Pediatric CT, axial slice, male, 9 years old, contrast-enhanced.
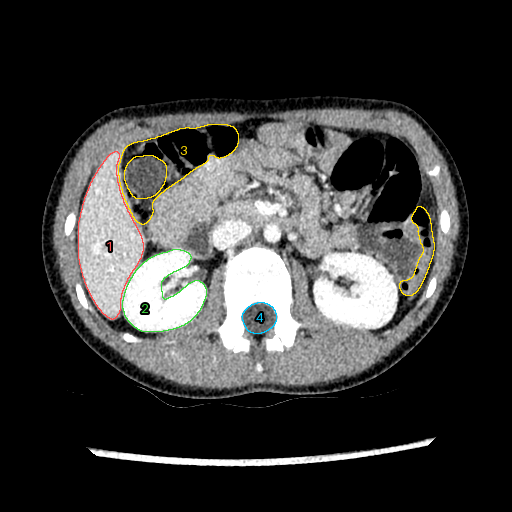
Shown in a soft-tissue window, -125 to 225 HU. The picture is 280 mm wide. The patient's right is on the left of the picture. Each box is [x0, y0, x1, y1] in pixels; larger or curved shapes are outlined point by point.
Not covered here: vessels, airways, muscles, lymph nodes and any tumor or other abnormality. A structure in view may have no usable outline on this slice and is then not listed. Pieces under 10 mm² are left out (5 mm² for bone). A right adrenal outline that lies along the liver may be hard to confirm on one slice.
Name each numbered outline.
1: liver
2: right kidney
3: large bowel
4: vertebral canal
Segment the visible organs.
[{"structure": "vertebral canal", "location": ["[241, 302, 276, 333]"]},
{"structure": "liver", "location": ["outline 114,151 119,153 116,165 119,189 141,235 143,251 122,291 119,313 111,319 97,307 84,282 78,259 78,221 92,178"]},
{"structure": "gallbladder", "location": ["[126, 157, 164, 196]"]},
{"structure": "pancreas", "location": ["[221, 200, 257, 215]"]},
{"structure": "duodenum", "location": ["outline 216,210 219,210 219,213 225,217 225,219 220,222 211,233 213,255 205,259 197,259 192,256 192,253 190,251 179,247 177,245 177,242 192,223", "[243, 216, 289, 228]"]},
{"structure": "small bowel", "location": ["outline 270,121 314,124 340,130 352,137 373,135 384,139 393,134 410,145 420,165 422,193 409,216 416,228 421,251 408,277 396,280 381,261 358,251 331,250 317,258 302,254 293,243 296,234 288,230 296,202 294,195 254,179 244,186 237,198 224,199 215,209 192,221 172,247 160,248 144,241 140,227 152,219 154,202 163,193 207,163 211,156 224,159 232,155 241,138 255,138 257,127"]},
{"structure": "large bowel", "location": ["outline 207,124 233,126 238,133 235,149 220,158 210,155 205,163 167,188 153,201 153,212 146,223 137,222 128,208 119,182 118,164 124,148 133,142 154,138 179,128 195,128 with a hole 144,155 152,155 161,160 166,166 166,176 154,195 136,198 127,187 124,171 134,157", "outline 417,206 423,207 429,215 434,242 434,250 429,267 420,287 412,295 405,295 401,292 399,283 400,281 406,280 413,275 418,259 423,251 417,231 418,228 411,220 411,216"]},
{"structure": "right kidney", "location": ["outline 172,249 184,250 191,258 186,266 163,279 162,296 165,299 172,296 188,283 199,280 206,288 205,299 197,314 184,325 163,331 141,331 124,315 122,300 126,286 135,270 144,261"]},
{"structure": "left kidney", "location": ["outline 330,252 351,252 368,256 379,262 390,274 397,288 397,304 393,315 383,326 350,326 330,319 320,312 313,296 313,283 316,278 327,280 345,292 354,285 349,277 328,273 320,267 322,259"]},
{"structure": "bone", "location": ["[64, 213, 75, 235]", "[76, 284, 88, 308]", "[123, 334, 137, 341]", "outline 252,247 265,248 278,255 290,276 290,315 300,325 295,331 293,343 289,347 284,346 282,351 266,348 266,340 275,335 277,314 263,301 251,303 241,314 244,327 242,337 249,341 247,351 234,352 228,349 218,331 227,315 224,284 230,265 235,256", "[426, 278, 436, 297]", "[429, 166, 439, 175]", "[440, 210, 450, 232]"]},
{"structure": "body surface (skin)", "location": ["outline 300,96 345,96 397,102 417,113 443,142 461,178 468,212 465,260 447,306 428,333 398,362 364,383 332,393 316,396 252,393 223,399 186,399 141,386 84,342 66,319 50,287 42,254 42,222 50,187 62,160 92,123 119,108 192,98"]}]